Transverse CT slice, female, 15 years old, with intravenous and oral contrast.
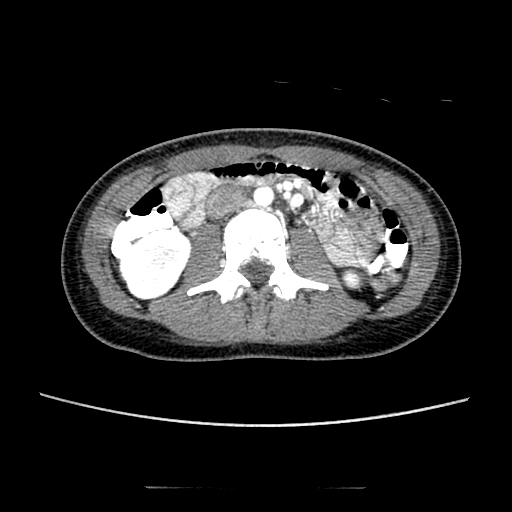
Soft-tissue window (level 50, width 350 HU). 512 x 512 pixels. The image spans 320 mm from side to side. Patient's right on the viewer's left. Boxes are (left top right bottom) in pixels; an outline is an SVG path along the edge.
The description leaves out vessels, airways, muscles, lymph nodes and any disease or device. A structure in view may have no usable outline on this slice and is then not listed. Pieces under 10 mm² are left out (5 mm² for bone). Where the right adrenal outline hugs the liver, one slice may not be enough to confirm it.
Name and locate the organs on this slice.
| Structure | Location |
|---|---|
| Large intestine | outline M164 182L165 185L162 192L163 202L171 217L172 225L157 227L146 231L134 239L118 256H115L111 251L110 241L121 216L145 191L156 184Z; (368 206 409 292) |
| Right kidney | outline M162 229L175 230L187 238L189 242L187 261L176 282L168 290L151 298L138 297L129 290L122 278L119 268L120 259L139 238Z |
| Small intestine | outline M250 160H278L329 170L355 179L363 187L366 207L381 221L383 237L376 252L361 267L332 264L313 222V217L321 209L316 194L307 184L290 176L253 186L221 181L206 196L204 222L192 230L179 225L164 195L166 184L172 178Z |
| Left kidney | (342 269 362 288) |
| Bones | outline M247 210H260L275 218L285 233L286 260L292 271L326 287H303L292 297L283 298L275 292L270 283L273 266L266 259L253 255L238 267L247 284L237 295L224 301L212 289L190 294V289L209 282L222 272L226 256V226L233 218Z |
| Skin surface | outline M226 128H295L348 138L388 154L427 182L449 211L461 250L457 288L449 305L433 325L412 342L390 353L326 361L268 358L164 361L117 349L96 338L75 315L62 283V242L76 206L106 171L131 154L173 138Z |